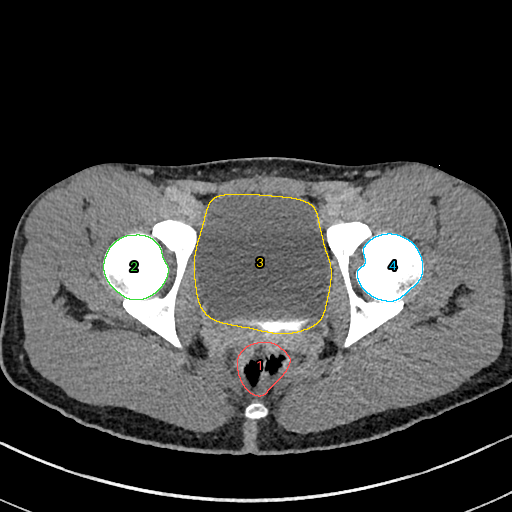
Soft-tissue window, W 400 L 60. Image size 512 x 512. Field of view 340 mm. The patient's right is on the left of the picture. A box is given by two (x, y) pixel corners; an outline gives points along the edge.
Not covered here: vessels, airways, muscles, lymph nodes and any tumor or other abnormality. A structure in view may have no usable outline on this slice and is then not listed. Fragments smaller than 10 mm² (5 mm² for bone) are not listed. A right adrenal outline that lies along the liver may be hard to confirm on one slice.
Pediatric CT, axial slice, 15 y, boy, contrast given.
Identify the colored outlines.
1: rectum
2: head of the right femur
3: bladder
4: head of the left femur
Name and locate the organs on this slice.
[{"structure": "bladder", "location": ["outline (224, 194) (291, 197) (314, 207) (331, 268) (325, 310) (316, 324) (297, 332) (272, 333) (222, 323) (202, 310) (196, 294) (194, 255) (208, 204) (214, 197)"]},
{"structure": "rectum", "location": ["(237, 342)-(290, 396)"]},
{"structure": "head of the right femur", "location": ["outline (136, 234) (148, 236) (159, 245) (168, 267) (167, 277) (162, 286) (155, 293) (143, 299) (129, 299) (121, 295) (109, 284) (103, 270) (104, 258) (109, 247) (123, 236)"]},
{"structure": "head of the left femur", "location": ["outline (387, 233) (397, 234) (411, 241) (422, 260) (422, 274) (418, 282) (404, 295) (393, 301) (371, 296) (361, 287) (357, 278) (357, 270) (365, 262) (363, 247) (373, 237)"]},
{"structure": "remaining bones", "location": ["outline (167, 219) (187, 224) (196, 233) (196, 242) (187, 260) (174, 304) (175, 332) (180, 347) (175, 346) (128, 313) (123, 306) (125, 299) (163, 298) (172, 288) (177, 272) (175, 252) (161, 240) (151, 236) (154, 225)", "(246, 404)-(266, 418)", "outline (353, 221) (365, 224) (370, 229) (372, 236) (366, 238) (348, 258) (351, 288) (365, 302) (372, 302) (375, 299) (393, 302) (401, 299) (403, 307) (393, 317) (345, 346) (350, 325) (349, 296) (337, 258) (327, 241) (327, 229) (341, 222)"]},
{"structure": "body surface (skin)", "location": ["outline (264, 156) (346, 166) (418, 162) (438, 168) (484, 193) (510, 229) (511, 383) (441, 415) (358, 445) (286, 455) (213, 455) (142, 445) (91, 429) (37, 402) (1, 374) (1, 305) (6, 293) (12, 241) (22, 214) (42, 192) (81, 170) (110, 162) (179, 166)"]}]